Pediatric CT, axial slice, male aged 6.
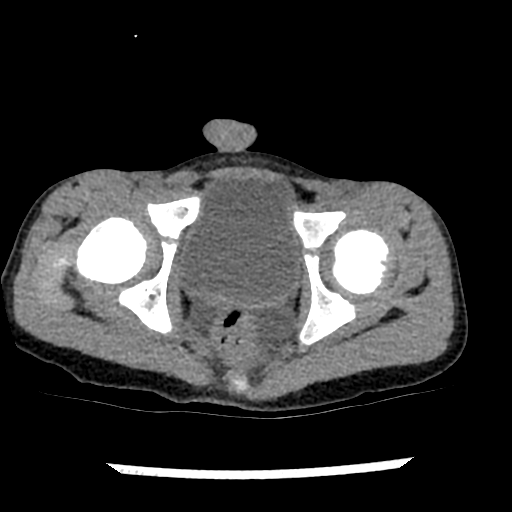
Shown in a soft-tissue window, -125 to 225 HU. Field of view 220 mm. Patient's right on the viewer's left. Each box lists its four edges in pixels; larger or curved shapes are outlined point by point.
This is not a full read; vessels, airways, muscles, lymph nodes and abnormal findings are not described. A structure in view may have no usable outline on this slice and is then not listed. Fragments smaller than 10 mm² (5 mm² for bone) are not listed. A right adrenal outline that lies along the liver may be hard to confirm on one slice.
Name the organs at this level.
Urinary bladder, rectum, right proximal femur and left femoral head.
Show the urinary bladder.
Outline (216, 178) (284, 178) (290, 184) (296, 203) (292, 226) (299, 245) (300, 271) (294, 293) (284, 301) (261, 307) (209, 305) (192, 299) (183, 289) (178, 277) (181, 247) (198, 217) (206, 187).
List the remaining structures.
- Rectum: outline (228, 307) (245, 307) (257, 316) (256, 335) (269, 354) (269, 360) (263, 367) (249, 370) (230, 367) (215, 353) (209, 339) (210, 325) (216, 313)
- Right proximal femur: left=52, top=257, right=72, bottom=268; outline (111, 217) (132, 221) (146, 242) (145, 257) (141, 267) (130, 278) (119, 283) (103, 283) (84, 277) (79, 273) (76, 265) (78, 248) (88, 233) (96, 225)
- Left femoral head: outline (357, 229) (369, 230) (379, 235) (388, 250) (386, 268) (382, 279) (374, 290) (365, 294) (357, 294) (345, 289) (337, 281) (333, 270) (333, 252) (336, 242) (345, 233)
- Other bones: outline (162, 242) (168, 244) (174, 243) (176, 245) (166, 282) (165, 298) (171, 328) (164, 333) (148, 327) (132, 310) (119, 301) (119, 296) (124, 290) (143, 281) (151, 280) (158, 274) (163, 262); outline (189, 197) (196, 197) (199, 200) (198, 212) (195, 219) (182, 228) (176, 238) (162, 235) (151, 220) (147, 209) (148, 204) (168, 203); outline (336, 211) (343, 212) (345, 214) (345, 216) (338, 223) (337, 227) (327, 235) (317, 247) (306, 247) (294, 225) (294, 213) (320, 213); outline (307, 254) (312, 257) (317, 256) (318, 273) (324, 287) (330, 292) (339, 294) (352, 305) (355, 314) (351, 320) (309, 344) (304, 343) (300, 338) (311, 306) (311, 285) (304, 258)
- Outer skin contour: outline (220, 120) (245, 124) (265, 150) (315, 172) (402, 186) (420, 196) (439, 215) (453, 243) (467, 312) (467, 335) (463, 348) (442, 373) (403, 389) (321, 407) (267, 413) (176, 403) (140, 391) (92, 385) (31, 355) (20, 346) (1, 306) (4, 302) (1, 264) (32, 205) (51, 186) (82, 172) (106, 168) (156, 170) (183, 162) (199, 152) (209, 126)